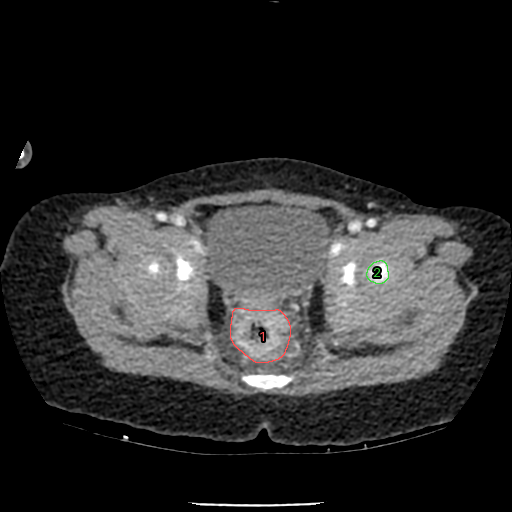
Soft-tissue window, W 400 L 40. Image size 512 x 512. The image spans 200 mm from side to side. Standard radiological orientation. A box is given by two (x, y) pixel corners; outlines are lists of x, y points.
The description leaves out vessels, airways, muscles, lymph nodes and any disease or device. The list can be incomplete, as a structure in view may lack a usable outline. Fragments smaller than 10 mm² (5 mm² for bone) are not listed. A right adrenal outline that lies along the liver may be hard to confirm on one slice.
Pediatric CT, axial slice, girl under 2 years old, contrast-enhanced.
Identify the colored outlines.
1: rectum
2: left femoral head
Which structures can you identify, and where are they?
Right femoral head at (147, 261)-(159, 274). Urinary bladder at outline (258, 205) (298, 208) (320, 215) (326, 221) (329, 239) (325, 270) (309, 288) (286, 296) (247, 295) (224, 288) (211, 275) (206, 257) (206, 234) (212, 218) (223, 210). Rectum at outline (234, 308) (280, 310) (290, 325) (290, 336) (284, 354) (272, 361) (255, 362) (239, 350) (230, 338) (230, 324). The left femoral head is at (366, 260)-(388, 283). Other bones: (177, 257)-(192, 280); (243, 375)-(291, 388); (342, 263)-(355, 284). Skin surface: outline (262, 157) (311, 162) (386, 186) (425, 204) (472, 206) (510, 221) (511, 271) (507, 298) (510, 307) (485, 367) (459, 409) (446, 421) (418, 431) (354, 445) (307, 447) (267, 440) (219, 443) (164, 436) (79, 415) (50, 402) (28, 371) (1, 306) (5, 302) (0, 272) (1, 246) (21, 216) (36, 203) (57, 194) (124, 190) (209, 164).